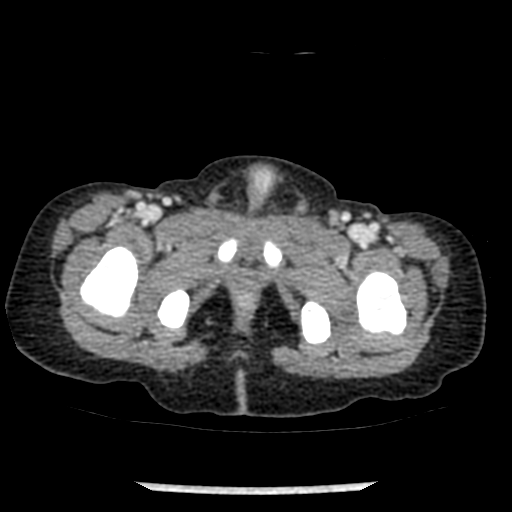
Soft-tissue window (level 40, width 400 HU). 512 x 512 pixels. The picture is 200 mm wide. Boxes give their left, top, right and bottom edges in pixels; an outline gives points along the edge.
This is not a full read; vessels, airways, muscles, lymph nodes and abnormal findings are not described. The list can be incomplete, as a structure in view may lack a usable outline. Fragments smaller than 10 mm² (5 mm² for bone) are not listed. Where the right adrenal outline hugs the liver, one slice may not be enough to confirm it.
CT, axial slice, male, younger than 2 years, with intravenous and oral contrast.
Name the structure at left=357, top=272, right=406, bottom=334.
Upper left femur.
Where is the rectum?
At left=235, top=288, right=254, bottom=311.
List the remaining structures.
- Prostate gland: left=236, top=267, right=257, bottom=286
- Upper right femur: outline (117, 247) (128, 250) (137, 264) (137, 278) (129, 298) (129, 306) (126, 312) (120, 316) (104, 313) (89, 305) (80, 293) (82, 284) (104, 255)
- Remaining bones: left=158, top=289, right=189, bottom=328; left=218, top=239, right=236, bottom=261; left=263, top=242, right=281, bottom=266; left=301, top=301, right=330, bottom=343
- Body surface (skin): outline (241, 155) (288, 160) (315, 172) (350, 198) (387, 210) (430, 214) (463, 233) (479, 261) (486, 299) (484, 336) (474, 358) (432, 392) (418, 398) (364, 401) (332, 413) (305, 418) (259, 419) (176, 413) (161, 406) (138, 387) (65, 377) (41, 367) (22, 351) (5, 310) (4, 295) (24, 238) (48, 202) (67, 190) (88, 183) (157, 184) (188, 176) (223, 158)